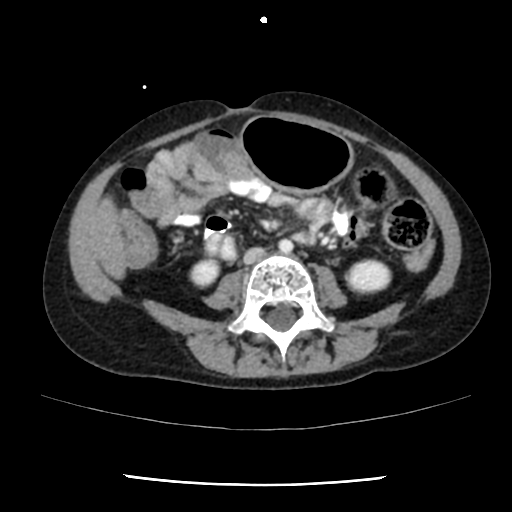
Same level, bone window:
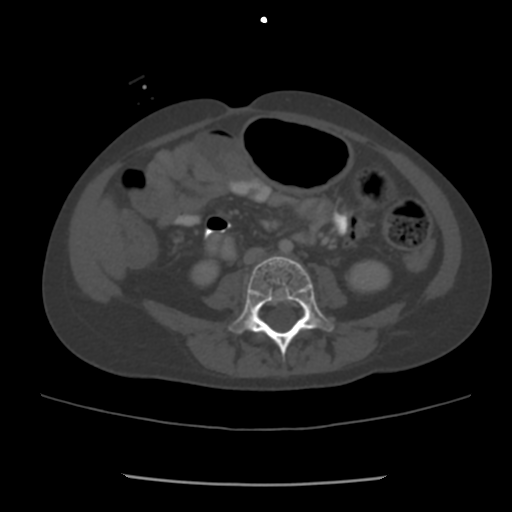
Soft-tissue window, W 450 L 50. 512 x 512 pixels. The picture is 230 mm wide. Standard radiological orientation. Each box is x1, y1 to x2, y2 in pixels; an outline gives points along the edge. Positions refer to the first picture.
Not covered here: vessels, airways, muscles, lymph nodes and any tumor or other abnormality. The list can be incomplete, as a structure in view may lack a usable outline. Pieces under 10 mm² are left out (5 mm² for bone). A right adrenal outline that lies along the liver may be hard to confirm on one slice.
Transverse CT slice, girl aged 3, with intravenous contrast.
Outlined structures:
Liver: outline [107, 194, 110, 194, 115, 202, 125, 272, 122, 279, 117, 279, 107, 274, 98, 263, 93, 250, 92, 234, 94, 218, 103, 198]. Small intestine at outline [211, 128, 226, 128, 235, 134, 249, 167, 272, 190, 297, 198, 325, 194, 338, 212, 359, 216, 366, 228, 366, 236, 352, 248, 344, 248, 339, 231, 329, 223, 321, 223, 317, 229, 317, 243, 303, 245, 290, 235, 306, 230, 309, 225, 288, 204, 273, 208, 234, 193, 211, 199, 205, 206, 203, 217, 217, 214, 232, 223, 230, 231, 238, 249, 231, 266, 203, 254, 203, 221, 194, 226, 158, 228, 133, 208, 119, 185, 122, 170, 127, 166, 145, 167, 158, 149, 171, 149, 192, 135] with a hole [173, 178, 185, 188, 194, 189, 195, 195, 188, 197, 184, 191, 176, 197]; x1=259 y1=218 x2=283 y2=233. Large intestine at outline [122, 208, 131, 210, 137, 214, 148, 222, 154, 230, 158, 255, 156, 260, 145, 268, 131, 268, 128, 267, 126, 263, 119, 220, 119, 211]; outline [260, 115, 292, 118, 337, 132, 351, 146, 351, 169, 341, 180, 313, 195, 297, 195, 272, 187, 255, 172, 240, 140, 245, 122]; outline [369, 165, 379, 166, 387, 171, 393, 177, 398, 192, 416, 198, 428, 208, 436, 247, 431, 263, 425, 271, 412, 273, 407, 270, 401, 250, 392, 246, 382, 234, 383, 215, 379, 211, 363, 208, 354, 196, 352, 175]. The right kidney is at outline [202, 259, 215, 259, 219, 262, 220, 266, 219, 275, 216, 281, 212, 285, 202, 288, 194, 285, 190, 279, 190, 270, 192, 266]. Left kidney: outline [366, 258, 380, 260, 385, 263, 391, 270, 391, 284, 385, 291, 371, 295, 359, 295, 354, 293, 348, 287, 345, 278, 346, 272, 353, 263]. Bones at outline [272, 256, 283, 256, 301, 265, 309, 276, 318, 309, 333, 326, 330, 331, 321, 327, 300, 330, 288, 344, 283, 357, 278, 345, 263, 332, 244, 329, 238, 333, 229, 329, 244, 309, 246, 290, 254, 267] with a hole [273, 297, 294, 299, 303, 306, 303, 314, 286, 334, 275, 333, 259, 314, 258, 307]. Skin surface: outline [279, 92, 315, 94, 356, 110, 419, 154, 457, 191, 481, 230, 489, 256, 489, 294, 472, 331, 452, 349, 416, 366, 375, 373, 337, 385, 298, 389, 230, 389, 127, 376, 97, 367, 74, 353, 50, 322, 44, 303, 43, 277, 54, 226, 68, 196, 85, 171, 118, 137, 161, 109, 194, 100, 242, 106].